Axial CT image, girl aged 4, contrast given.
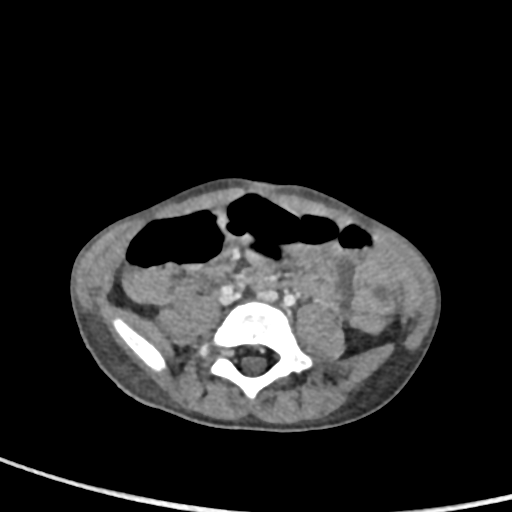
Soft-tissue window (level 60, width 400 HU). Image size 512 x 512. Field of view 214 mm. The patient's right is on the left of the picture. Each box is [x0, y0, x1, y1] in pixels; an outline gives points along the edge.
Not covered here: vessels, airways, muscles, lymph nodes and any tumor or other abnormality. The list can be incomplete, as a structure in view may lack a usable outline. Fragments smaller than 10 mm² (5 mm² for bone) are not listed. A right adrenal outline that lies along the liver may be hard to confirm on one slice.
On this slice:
[{"structure": "large intestine", "location": ["outline 246,191 261,192 299,211 361,224 373,235 375,248 364,254 349,254 333,244 292,246 285,251 283,263 275,263 247,251 240,255 224,278 202,290 184,292 169,303 143,304 127,296 121,286 124,249 144,223 154,217 223,204", "outline 375,284 382,284 389,288 396,301 396,312 392,322 384,330 377,335 372,335 352,327 350,325 350,320 356,316 365,315 370,312 371,307 368,298 368,291"], "area": "28.4 cm²"},
{"structure": "small intestine", "location": ["outline 330,245 352,256 366,255 378,249 393,269 396,277 393,285 376,282 367,289 369,311 366,313 344,320 328,301 313,296 303,297 294,286 254,291 242,274 242,267 250,264 243,255 245,253 283,265 290,248"], "area": "11.3 cm²"},
{"structure": "bones", "location": ["outline 117,319 121,320 158,351 164,362 164,366 161,369 156,370 152,368 128,345 114,325 114,321", "[200, 346, 206, 354]", "outline 249,302 264,303 279,310 286,317 297,346 311,361 308,367 274,379 252,398 230,379 211,371 215,362 223,358 242,375 258,377 280,360 280,355 275,350 261,343 223,346 214,341 216,332 230,312"]},
{"structure": "skin surface", "location": ["outline 224,178 296,185 321,192 394,229 428,261 440,291 440,313 435,333 411,377 380,408 349,423 305,432 215,428 137,401 120,389 96,363 81,337 71,302 71,274 81,250 107,226 147,210 188,188"]}]